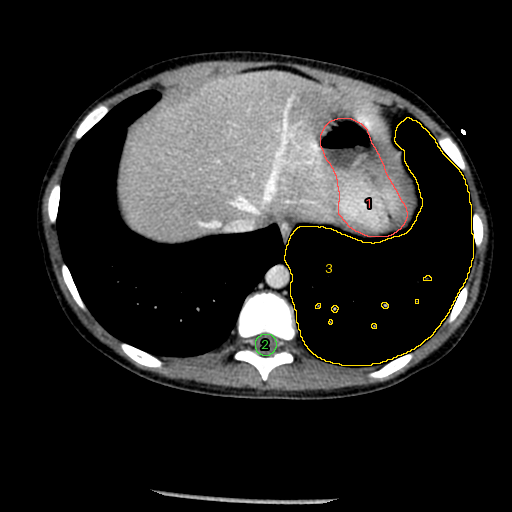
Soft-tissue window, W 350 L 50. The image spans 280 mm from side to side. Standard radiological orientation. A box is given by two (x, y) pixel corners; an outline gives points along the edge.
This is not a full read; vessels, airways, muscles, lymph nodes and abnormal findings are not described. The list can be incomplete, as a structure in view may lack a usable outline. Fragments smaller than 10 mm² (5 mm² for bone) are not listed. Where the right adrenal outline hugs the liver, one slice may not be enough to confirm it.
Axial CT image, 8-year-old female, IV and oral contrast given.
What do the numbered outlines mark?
1: stomach
2: spinal canal
3: left lung
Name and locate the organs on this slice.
| Label | Position |
|---|---|
| Right lung | outline (149, 90) (158, 96) (125, 126) (115, 167) (113, 205) (122, 224) (133, 234) (160, 246) (181, 246) (204, 238) (245, 234) (275, 225) (284, 246) (283, 258) (271, 265) (244, 297) (227, 336) (215, 347) (196, 355) (152, 353) (113, 335) (82, 298) (64, 260) (58, 235) (62, 180) (76, 145) (116, 106) |
| Liver | outline (256, 70) (296, 74) (362, 100) (389, 139) (411, 185) (413, 199) (410, 202) (403, 200) (368, 129) (355, 117) (342, 115) (328, 119) (318, 138) (323, 160) (336, 180) (336, 214) (333, 218) (319, 221) (271, 219) (260, 227) (209, 233) (182, 243) (154, 241) (129, 227) (120, 213) (117, 200) (117, 177) (129, 127) (160, 98) (175, 90) (218, 76) |
| Spinal canal | outline (261, 334) (271, 334) (275, 338) (276, 347) (274, 351) (269, 355) (262, 355) (256, 351) (255, 340) |
| Esophagus | (279, 220)-(292, 241) |
| Left lung | outline (406, 117) (416, 120) (429, 132) (465, 179) (471, 204) (471, 266) (445, 318) (433, 334) (414, 349) (371, 365) (341, 365) (325, 361) (313, 354) (300, 336) (290, 296) (292, 275) (284, 260) (286, 245) (299, 226) (323, 226) (372, 243) (403, 234) (411, 227) (422, 199) (416, 180) (404, 161) (404, 151) (394, 141) (396, 127) |
| Stomach | outline (337, 118) (351, 118) (367, 129) (385, 171) (406, 207) (404, 224) (391, 235) (364, 235) (349, 227) (338, 214) (336, 176) (320, 146) (324, 126) |
| Skeleton | (48, 186)-(59, 220); outline (64, 266) (67, 268) (69, 272) (82, 306) (75, 300) (64, 280) (62, 273) (62, 269); outline (101, 107) (106, 108) (104, 114) (83, 134) (78, 137) (76, 134) (80, 125) (92, 112); outline (124, 345) (131, 346) (150, 355) (160, 363) (159, 365) (147, 366) (137, 362) (124, 351); outline (241, 351) (252, 352) (261, 358) (272, 358) (276, 354) (287, 353) (291, 355) (292, 360) (288, 363) (283, 363) (275, 366) (267, 374) (267, 377) (263, 379) (260, 372) (253, 364) (236, 358) (236, 354); outline (264, 293) (277, 296) (283, 300) (288, 307) (291, 327) (293, 330) (293, 335) (289, 339) (285, 339) (265, 330) (247, 337) (240, 334) (239, 321) (243, 308) (250, 298); outline (406, 355) (410, 356) (410, 358) (406, 364) (399, 369) (383, 377) (376, 377) (372, 375) (374, 372) (379, 371) (394, 360); (440, 138)-(464, 168); (450, 289)-(466, 320); (473, 215)-(482, 243) |
| Outer skin contour | outline (222, 51) (300, 56) (388, 78) (418, 95) (457, 135) (487, 201) (493, 249) (481, 305) (460, 340) (439, 360) (390, 387) (351, 397) (219, 397) (171, 388) (136, 375) (97, 350) (71, 324) (50, 283) (38, 235) (38, 198) (52, 159) (87, 108) (126, 78) (170, 58) |